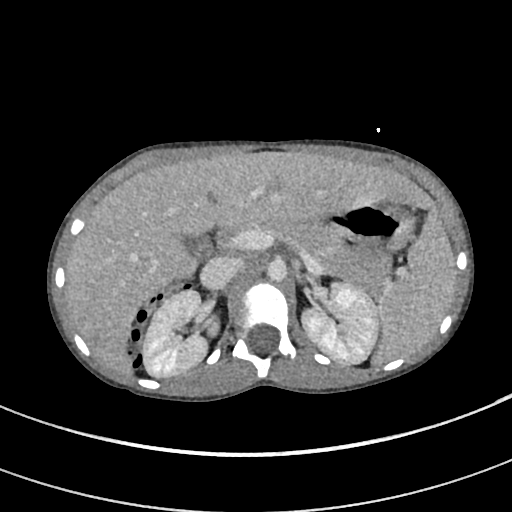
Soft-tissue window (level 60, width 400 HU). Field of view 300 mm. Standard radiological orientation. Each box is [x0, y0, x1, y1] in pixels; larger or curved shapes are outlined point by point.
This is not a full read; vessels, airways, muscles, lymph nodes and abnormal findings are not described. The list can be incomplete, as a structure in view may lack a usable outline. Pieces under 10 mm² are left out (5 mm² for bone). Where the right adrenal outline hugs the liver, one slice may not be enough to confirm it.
Axial CT, 7 y, male, with contrast.
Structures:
Liver at outline 264,152 316,155 385,168 423,190 438,211 400,202 363,203 342,207 317,219 269,219 184,231 179,236 179,243 183,252 196,262 194,272 158,286 135,312 126,340 132,375 108,366 81,337 66,297 68,259 91,213 110,192 142,172 191,160; 101.1 cm². Large intestine: outline 183,278 187,278 192,283 192,286 177,291 164,299 155,308 147,320 141,339 142,365 139,368 134,369 130,360 128,339 132,322 138,310 158,288 168,282; 5.1 cm². Right kidney at outline 185,290 192,290 199,294 200,306 195,315 184,317 183,323 174,332 181,336 182,340 194,335 204,337 207,341 207,352 199,363 182,373 169,377 155,377 148,373 143,360 148,325 155,311 166,300; [207, 317, 219, 337]; 13.8 cm². Gallbladder at [181, 232, 213, 259]; 2.5 cm². Pancreas at outline 235,225 242,225 245,228 235,233 231,237 230,245 235,250 235,254 225,255 221,252 219,248 219,237 223,230; outline 276,220 303,222 323,228 329,235 325,249 332,255 359,246 375,247 388,252 392,258 391,270 383,279 384,289 379,300 376,302 360,285 344,281 326,272 319,262 289,235 261,226 265,221; 14.4 cm². The spinal canal is at [248, 324, 279, 351]. Left kidney: outline 334,282 359,287 369,296 377,309 379,318 377,339 367,357 356,364 341,363 325,354 311,340 302,325 302,313 308,308 321,310 337,325 340,322 342,316 330,299 329,289; 14.7 cm². Small intestine at outline 332,232 341,237 350,247 335,253 329,252 327,248 331,241 330,234; 1.1 cm². The stomach is at outline 354,206 399,207 409,212 414,219 414,230 408,243 400,249 388,249 350,233 328,219 330,214; 9.3 cm². Spleen: outline 428,213 435,214 441,222 451,248 454,264 451,301 436,331 424,345 407,355 372,365 372,356 381,337 380,299 393,280 408,272 409,248 418,239; 24.4 cm². Bones at [56, 269, 63, 286]; [72, 220, 83, 233]; [75, 337, 88, 353]; [140, 380, 157, 388]; [208, 350, 219, 363]; outline 240,340 245,344 250,354 263,360 269,360 269,366 267,373 265,375 260,376 258,374 257,368 249,360 234,355 234,348 238,341; outline 258,284 268,284 273,286 285,299 287,305 287,335 295,350 295,354 292,356 281,352 279,349 281,335 280,331 275,326 266,322 259,322 252,325 247,324 248,308 246,305 246,294 252,287; [315, 354, 328, 363]; [386, 360, 401, 369]; [440, 317, 450, 331]; [457, 253, 465, 268]. The skin surface is at outline 305,138 358,141 395,150 426,166 450,190 469,229 474,278 465,315 448,342 426,362 403,375 342,393 304,393 277,387 256,387 214,401 166,401 119,389 90,372 62,339 50,311 46,288 52,243 64,217 81,195 116,163 151,145 189,140 278,141.